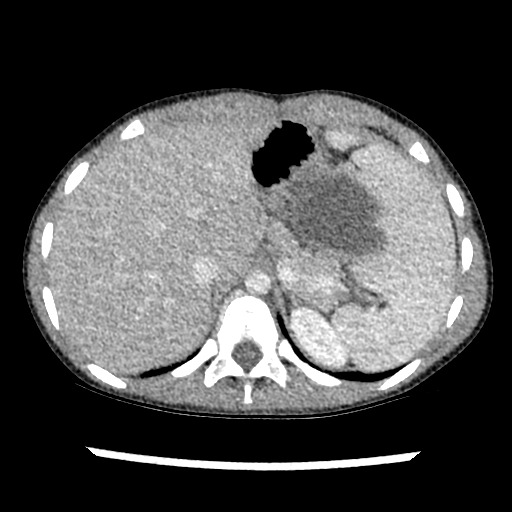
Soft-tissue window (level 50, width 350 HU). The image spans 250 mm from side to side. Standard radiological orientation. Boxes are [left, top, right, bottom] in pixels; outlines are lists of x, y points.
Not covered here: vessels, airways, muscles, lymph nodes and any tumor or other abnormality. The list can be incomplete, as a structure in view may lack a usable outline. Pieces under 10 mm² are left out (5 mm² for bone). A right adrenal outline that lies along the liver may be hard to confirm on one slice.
Axial CT image, 4 y, girl, IV contrast given.
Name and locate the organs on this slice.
| Structure | Location |
|---|---|
| Spinal canal | [231, 339, 262, 367] |
| Left lung | [346, 374, 366, 379] |
| Liver | outline 208,118 269,121 243,155 259,207 261,238 245,264 214,287 212,319 193,351 156,368 131,373 109,370 76,346 56,306 50,280 50,254 58,216 94,164 113,149 172,122 |
| Spleen | outline 326,127 362,134 412,160 438,187 453,227 457,271 453,296 445,316 410,359 377,372 364,371 353,362 330,317 346,303 384,308 385,301 378,293 364,289 343,265 303,243 287,217 292,194 314,167 320,163 339,164 357,148 366,145 361,143 346,151 333,149 322,136 |
| Stomach | outline 282,116 300,118 312,124 318,132 323,154 294,186 283,212 269,216 261,205 250,177 246,155 257,138 274,120 |
| Pancreas | outline 276,223 288,228 300,247 313,260 329,270 342,282 349,293 344,300 325,312 314,307 299,295 294,274 266,236 268,227 |
| Left adrenal gland | [283, 288, 302, 307] |
| Left kidney | [289, 307, 348, 368] |
| Bones | [41, 222, 53, 257]; [42, 287, 58, 328]; [64, 162, 88, 193]; [88, 364, 125, 387]; [121, 120, 144, 139]; outline 245,295 259,299 269,310 277,332 275,353 286,372 285,385 282,386 265,375 252,377 249,374 263,357 263,352 252,337 245,335 233,345 230,353 242,369 243,375 225,375 207,386 204,383 205,372 217,357 216,353 189,374 174,376 172,372 195,357 209,339 212,339 217,350 220,350 217,334 225,307 237,297; [244, 385, 251, 403]; outline 283,340 285,340 289,344 294,354 302,362 320,372 337,379 340,382 337,385 328,386 319,384 314,381 292,361 283,355 280,355 278,351 278,346; outline 415,360 419,360 420,362 417,367 407,377 385,389 379,388 386,380; [409, 142, 428, 162]; [446, 184, 463, 215]; [446, 296, 462, 327]; [461, 237, 472, 270] |
| Skin surface | outline 212,88 245,88 274,93 319,89 350,92 396,110 436,142 475,202 492,263 493,290 489,311 477,334 460,353 422,383 400,395 348,413 302,419 203,417 150,409 99,393 62,363 34,320 23,284 25,239 40,200 70,158 122,115 160,98 |